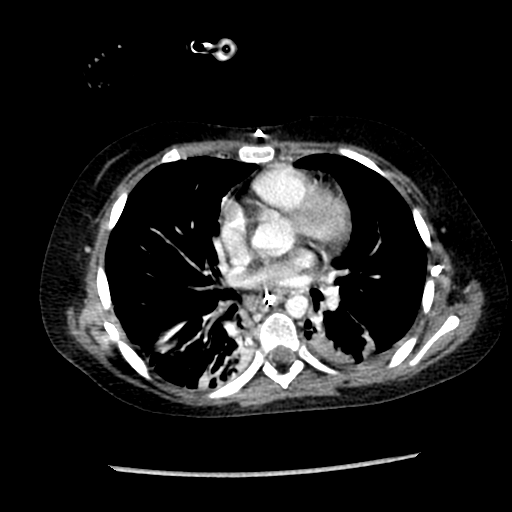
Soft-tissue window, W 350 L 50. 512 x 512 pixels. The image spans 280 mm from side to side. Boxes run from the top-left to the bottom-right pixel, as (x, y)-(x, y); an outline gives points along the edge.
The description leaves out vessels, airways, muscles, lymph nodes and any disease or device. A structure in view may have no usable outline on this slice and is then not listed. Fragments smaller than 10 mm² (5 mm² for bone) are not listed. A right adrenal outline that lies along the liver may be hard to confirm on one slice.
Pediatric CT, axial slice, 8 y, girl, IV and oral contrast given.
Outlined structures:
Spinal canal: outline (276, 346) (286, 346) (291, 351) (292, 358) (290, 362) (280, 364) (270, 359) (270, 351) (272, 348). Right lung at outline (203, 156) (255, 166) (221, 197) (217, 230) (211, 235) (217, 260) (211, 263) (205, 257) (200, 266) (160, 230) (152, 226) (149, 229) (193, 269) (211, 280) (205, 285) (190, 283) (185, 288) (196, 292) (218, 290) (224, 296) (210, 311) (200, 315) (200, 327) (189, 335) (184, 332) (184, 327) (191, 320) (187, 315) (154, 316) (152, 320) (159, 327) (152, 343) (144, 349) (128, 336) (114, 308) (116, 304) (112, 300) (106, 272) (110, 236) (128, 197) (145, 176) (162, 164) (179, 160) (186, 162); outline (216, 323) (221, 327) (225, 335) (223, 346) (208, 360) (193, 387) (189, 387) (186, 383) (180, 385) (166, 379) (156, 370) (157, 363) (151, 363) (151, 358) (154, 354) (159, 357) (167, 356) (170, 358) (180, 358) (189, 346) (195, 342) (200, 342) (201, 344) (196, 350) (199, 352) (194, 358) (196, 360) (202, 353) (212, 347) (213, 335) (210, 331). The left lung is at outline (314, 154) (354, 160) (385, 179) (409, 208) (424, 245) (425, 275) (412, 323) (401, 337) (381, 351) (368, 328) (360, 323) (363, 344) (358, 360) (326, 334) (324, 315) (334, 312) (341, 301) (340, 286) (336, 281) (351, 272) (348, 267) (341, 267) (340, 261) (350, 242) (353, 224) (350, 204) (339, 182) (328, 171) (296, 165) (300, 159) with a hole (380, 236) (382, 243) (370, 256) (368, 254); (311, 290)-(321, 302). The heart is at outline (269, 165) (286, 165) (327, 174) (335, 180) (345, 198) (351, 232) (331, 275) (323, 283) (298, 289) (244, 289) (231, 286) (224, 277) (216, 237) (222, 202) (235, 186). The esophagus is at outline (261, 291) (274, 291) (282, 295) (283, 302) (281, 307) (277, 310) (270, 312) (260, 311) (256, 306) (255, 298) (256, 295). Right breast at outline (141, 129) (150, 129) (155, 132) (160, 142) (158, 150) (130, 168) (101, 203) (91, 205) (81, 200) (76, 193) (75, 186) (87, 165) (111, 144). The skeleton is at outline (100, 269) (105, 275) (109, 291) (109, 304) (105, 308) (103, 307) (97, 292) (97, 276) (98, 271); (108, 194)-(126, 227); outline (120, 342) (127, 345) (138, 357) (145, 370) (145, 376) (139, 373) (124, 357) (119, 346); (162, 149)-(179, 161); outline (257, 351) (259, 351) (263, 356) (263, 361) (253, 375) (245, 383) (233, 393) (224, 396) (212, 395) (214, 392) (235, 378) (233, 377) (237, 378) (240, 376) (251, 365); outline (245, 146) (262, 148) (270, 147) (273, 150) (273, 155) (267, 161) (246, 161) (240, 157) (240, 149); outline (275, 313) (285, 315) (293, 324) (295, 329) (295, 335) (299, 342) (297, 349) (293, 350) (281, 344) (277, 345) (268, 351) (266, 351) (263, 348) (260, 338) (256, 332) (258, 333) (260, 331) (261, 325); outline (297, 360) (303, 364) (302, 368) (285, 388) (268, 376) (263, 369) (265, 363) (267, 362) (274, 368) (277, 375) (282, 376) (290, 371) (290, 368); outline (302, 346) (304, 346) (305, 349) (322, 365) (331, 371) (315, 367) (301, 356) (299, 350); outline (342, 149) (346, 149) (366, 157) (372, 161) (385, 174) (380, 173) (363, 163) (343, 154) (341, 152); (391, 339)-(415, 366); outline (452, 315) (459, 320) (458, 324) (453, 329) (447, 331) (436, 339) (418, 361) (411, 365) (410, 362) (440, 329) (445, 321); (414, 210)-(431, 246); (422, 281)-(434, 311). The outer skin contour is at outline (314, 115) (368, 118) (405, 132) (434, 156) (474, 210) (491, 238) (510, 282) (510, 297) (495, 342) (477, 364) (449, 381) (377, 405) (197, 419) (149, 413) (132, 407) (109, 394) (57, 351) (46, 333) (40, 311) (42, 263) (62, 204) (78, 175) (96, 154) (125, 134) (156, 122) (192, 121) (249, 127).